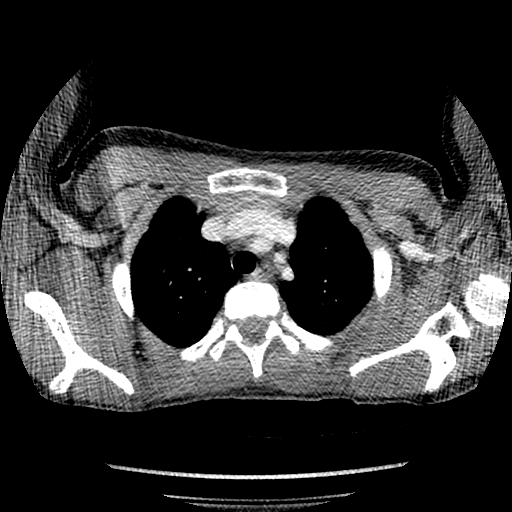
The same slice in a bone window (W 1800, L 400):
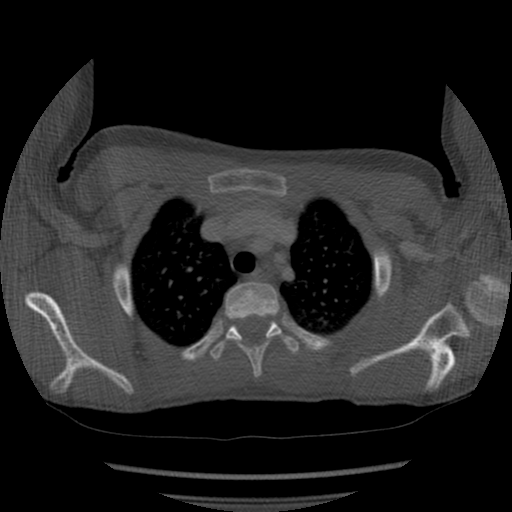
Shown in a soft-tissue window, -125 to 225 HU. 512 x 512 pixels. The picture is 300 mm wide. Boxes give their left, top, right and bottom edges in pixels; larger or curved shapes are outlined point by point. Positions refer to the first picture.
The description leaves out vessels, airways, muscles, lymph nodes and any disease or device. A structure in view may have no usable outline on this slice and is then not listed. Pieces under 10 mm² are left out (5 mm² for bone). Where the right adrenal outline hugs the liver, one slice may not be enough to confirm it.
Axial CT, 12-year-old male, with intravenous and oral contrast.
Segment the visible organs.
[{"structure": "spinal canal", "location": ["left=241, top=316, right=265, bottom=341"]},
{"structure": "right lung", "location": ["outline (174, 198) (190, 204) (194, 214) (202, 218) (200, 237) (223, 247) (229, 267) (237, 276) (223, 293) (221, 304) (206, 331) (188, 345) (169, 343) (143, 321) (134, 302) (132, 288) (132, 260) (136, 250) (160, 208)"]},
{"structure": "left lung", "location": ["outline (319, 198) (330, 200) (342, 211) (358, 232) (371, 260) (371, 289) (367, 300) (341, 328) (328, 333) (300, 325) (280, 292) (282, 283) (291, 282) (296, 277) (290, 263) (290, 247) (298, 236) (300, 216) (310, 202)"]},
{"structure": "esophagus", "location": ["left=253, top=264, right=273, bottom=280"]},
{"structure": "bones", "location": ["outline (32, 291) (47, 294) (57, 303) (70, 328) (74, 341) (89, 356) (122, 374) (131, 384) (133, 389) (131, 393) (126, 392) (101, 371) (90, 367) (78, 369) (64, 391) (60, 392) (50, 387) (54, 378) (64, 369) (66, 357) (46, 320) (26, 305) (24, 301) (25, 294)", "left=112, top=264, right=132, bottom=316", "outline (220, 319) (222, 321) (222, 332) (208, 346) (204, 353) (194, 360) (184, 359) (181, 353) (187, 348) (200, 341)", "left=208, top=168, right=287, bottom=196", "outline (271, 321) (274, 321) (277, 324) (281, 329) (281, 332) (285, 336) (292, 337) (298, 343) (298, 349) (295, 353) (293, 353) (286, 346) (279, 335) (273, 336) (269, 340) (263, 351) (261, 360) (261, 373) (257, 377) (253, 373) (253, 368) (248, 356) (232, 339) (227, 339) (225, 341) (224, 347) (216, 360) (211, 356) (210, 351) (216, 344) (225, 339) (226, 332) (230, 326) (234, 325) (237, 328) (242, 337) (240, 342) (243, 345) (251, 348) (255, 345) (261, 345) (267, 339) (265, 333)", "left=224, top=281, right=279, bottom=319", "outline (284, 314) (287, 317) (287, 319) (293, 322) (296, 326) (311, 334) (325, 338) (330, 343) (319, 350) (310, 349) (300, 338) (282, 323) (282, 318)", "outline (448, 303) (461, 315) (465, 324) (469, 328) (471, 326) (471, 328) (468, 337) (451, 335) (445, 340) (453, 352) (455, 365) (436, 388) (426, 389) (426, 383) (431, 373) (431, 362) (427, 352) (422, 349) (412, 349) (390, 356) (365, 367) (354, 375) (351, 374) (350, 368) (360, 360) (395, 349) (414, 338) (427, 319)", "left=374, top=248, right=391, bottom=297", "left=465, top=274, right=508, bottom=326"]},
{"structure": "skin surface", "location": ["outline (84, 71) (92, 80) (91, 119) (96, 128) (146, 126) (256, 150) (392, 150) (428, 162) (442, 173) (449, 185) (453, 181) (442, 139) (442, 120) (446, 103) (450, 100) (458, 102) (485, 143) (510, 212) (510, 300) (491, 355) (473, 387) (454, 400) (429, 405) (367, 405) (340, 399) (213, 399) (137, 412) (72, 407) (45, 397) (24, 364) (1, 299) (1, 212) (20, 156) (35, 126) (67, 83)"]}]